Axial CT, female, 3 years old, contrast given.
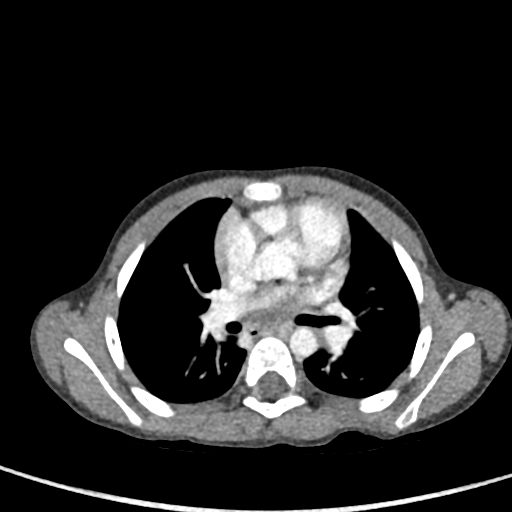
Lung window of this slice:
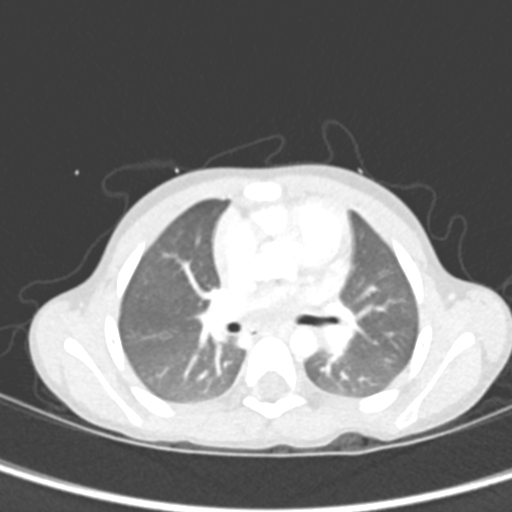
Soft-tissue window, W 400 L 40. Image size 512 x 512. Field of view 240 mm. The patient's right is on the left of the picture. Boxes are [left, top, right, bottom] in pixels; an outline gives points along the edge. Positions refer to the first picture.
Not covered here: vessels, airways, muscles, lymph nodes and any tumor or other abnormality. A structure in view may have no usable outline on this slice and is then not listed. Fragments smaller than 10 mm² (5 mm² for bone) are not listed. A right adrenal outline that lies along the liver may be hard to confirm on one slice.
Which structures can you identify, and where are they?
Right lung at outline 207,198 227,199 229,205 214,234 213,255 220,284 204,295 208,305 199,316 201,337 210,336 222,341 228,334 227,325 236,322 240,328 235,334 235,342 245,351 245,358 233,383 222,394 197,402 167,401 152,393 128,363 118,330 119,307 146,249 176,216. Thymus at outline 231,206 236,209 240,216 230,225 225,234 224,287 222,287 222,279 215,259 214,245 220,221 226,211; outline 310,195 319,195 332,198 341,204 346,217 349,242 344,228 334,210 326,204 312,199 307,199 306,198. Heart at outline 302,201 329,207 344,232 348,262 339,289 319,305 287,300 271,308 232,316 225,303 225,244 230,228 257,208. Esophagus at [246, 322, 269, 339]. Spinal canal at [258, 372, 286, 397]. The left lung is at outline 352,211 392,250 413,293 418,318 417,337 407,364 384,388 364,396 322,389 308,377 304,368 308,358 323,352 326,364 322,369 328,373 360,331 358,320 367,311 355,313 340,297 352,266 353,242 349,219. The bones are at outline 68,338 75,340 83,348 110,387 141,420 139,424 133,423 129,419 119,404 107,392 93,371 83,361 65,349 64,342; outline 108,317 114,321 117,329 123,356 123,367 121,369 116,365 113,360 106,342 104,329 105,322; outline 140,244 143,244 143,249 139,259 119,296 117,293 118,275 125,262; outline 134,387 142,389 164,402 171,410 172,414 169,416 161,416 150,411 134,395 132,391 132,388; outline 290,395 298,396 302,398 304,401 299,405 295,405 287,409 275,417 267,417 247,406 244,403 244,400 248,397 252,397 260,403 275,403 278,400; [245, 183, 279, 200]; [246, 337, 295, 386]; [360, 390, 396, 412]; outline 394,242 396,242 405,251 414,263 419,273 423,294 421,301 418,300 412,284 398,259 394,248; outline 466,332 469,332 473,335 474,342 470,346 456,354 447,363 434,384 419,403 415,419 408,423 406,423 403,420 401,422 403,426 399,427 396,424 398,418 425,389 439,369 454,342 462,334; outline 427,326 429,326 431,330 431,339 428,351 420,368 416,374 411,377 411,363 416,343 422,330. Skin surface: outline 290,166 337,168 380,186 411,213 437,260 450,274 488,290 510,306 510,361 487,388 464,411 424,431 393,439 350,434 315,447 234,449 140,439 89,421 67,405 44,380 34,361 30,344 34,321 47,304 92,274 116,229 133,207 157,188 194,172.